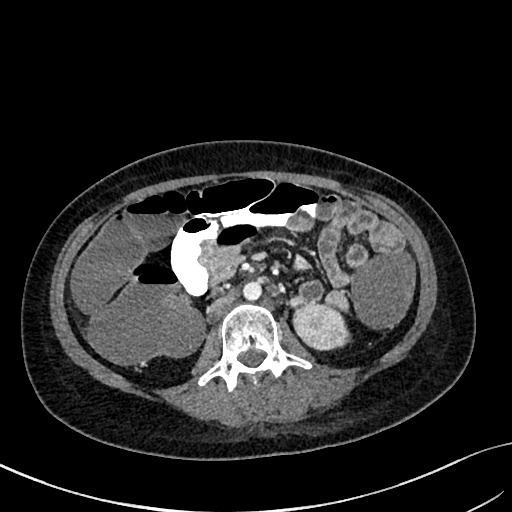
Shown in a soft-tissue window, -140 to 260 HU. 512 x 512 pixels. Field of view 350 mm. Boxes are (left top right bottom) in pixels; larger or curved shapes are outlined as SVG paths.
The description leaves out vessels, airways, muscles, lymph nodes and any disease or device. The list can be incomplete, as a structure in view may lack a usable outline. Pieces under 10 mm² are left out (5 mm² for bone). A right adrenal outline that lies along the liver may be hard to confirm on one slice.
CT, axial slice, 15 y, female, with contrast.
Outlined structures:
Large intestine: outline M169 191H177L183 196L186 215L172 240L147 257L172 269L188 294V304L202 315L205 334L200 346L185 357L157 356L137 365H118L99 355L86 341L89 318L72 298V268L110 217L143 198Z; outline M394 252H406L415 262L413 295L406 312L397 323L389 328L373 329L363 323L356 313L352 300L351 277L376 254Z. Small intestine at outline M243 177L302 184L325 196L334 194L349 198L393 223L405 236V246L396 251H376L370 245L367 232L350 235L343 229L336 259L350 277L349 284L341 289L350 305L347 313L326 303L323 296L317 302L296 308L291 306L298 288L306 280L318 279L324 296L332 287L317 249L323 221H319L310 234L280 226L262 227L260 233L244 246L241 253L246 260L228 280L201 295H193L171 264L173 240L188 216L185 194L188 190Z; (250 251 267 261); (293 254 311 271); (346 242 368 269). The left kidney is at (292 304 349 350). Skeleton at outline M241 305L266 309L279 325L278 342L281 348L287 354L310 363L311 367L307 369L299 365H288L278 376L270 369L257 370L253 373L239 372L236 384L230 391L220 375L200 385L198 383L200 378L222 358L223 340L220 336L225 317Z with a hole M250 345L267 353L266 358L256 368L246 367L236 359V356Z. The outer skin contour is at outline M216 140H270L333 152L393 176L432 207L459 249L475 307L471 355L463 372L448 390L409 419L356 441L304 453L228 461L173 459L113 447L72 429L43 405L24 363L20 314L28 270L47 229L77 196L123 166L171 148Z.